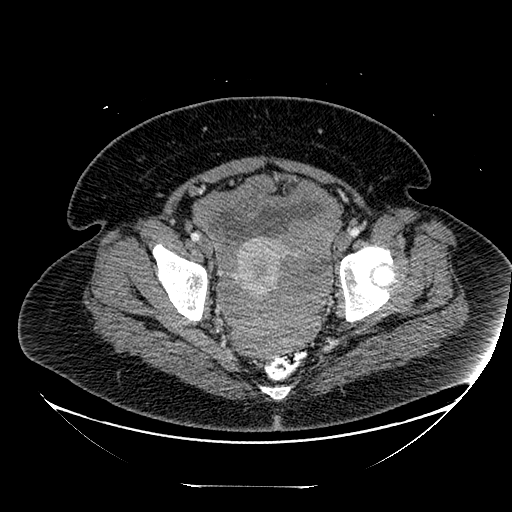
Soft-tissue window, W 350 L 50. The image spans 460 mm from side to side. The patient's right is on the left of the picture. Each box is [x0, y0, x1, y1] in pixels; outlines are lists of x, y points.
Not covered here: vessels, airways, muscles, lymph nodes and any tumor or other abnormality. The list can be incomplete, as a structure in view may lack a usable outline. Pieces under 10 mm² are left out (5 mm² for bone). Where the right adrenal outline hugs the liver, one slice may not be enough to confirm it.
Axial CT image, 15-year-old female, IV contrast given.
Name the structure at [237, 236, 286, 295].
Uterus and cervix.
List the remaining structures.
Urinary bladder: [235, 196, 260, 222]; about 4.6 cm² on this slice
Rectum: outline 304,346 308,349 306,357 292,373 283,379 278,380 271,379 269,377 265,370 265,363 268,360; about 7.0 cm² on this slice
Left femoral head: [372, 264, 395, 285]; about 3.1 cm² on this slice
Other bones: outline 158,244 179,257 198,264 206,271 206,296 200,319 189,319 180,313 170,300 166,289 159,279 158,266 153,254 153,249; [261, 386, 289, 398]; outline 365,247 378,247 390,253 392,263 390,265 385,263 377,266 371,275 372,281 380,288 385,289 389,297 385,303 372,313 360,319 349,321 345,315 340,263 346,256 356,253
Outer skin contour: outline 232,96 312,98 351,108 381,122 408,141 428,167 430,182 416,192 416,197 425,204 445,210 480,232 511,261 511,287 500,332 489,361 470,386 433,395 364,423 334,431 295,437 228,437 171,427 118,409 80,390 24,353 19,343 17,323 25,296 52,263 91,234 87,229 78,230 70,226 67,209 74,187 92,159 117,136 153,116 182,106